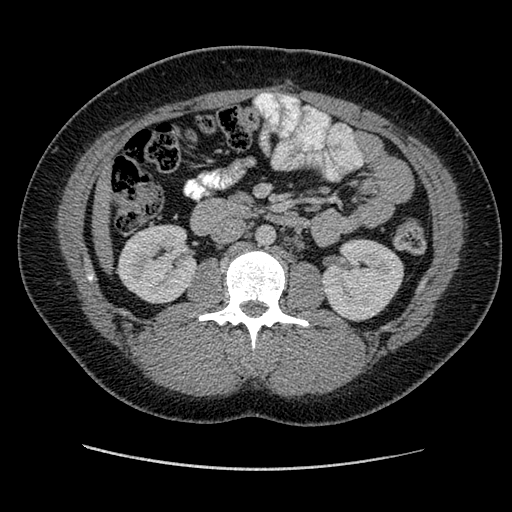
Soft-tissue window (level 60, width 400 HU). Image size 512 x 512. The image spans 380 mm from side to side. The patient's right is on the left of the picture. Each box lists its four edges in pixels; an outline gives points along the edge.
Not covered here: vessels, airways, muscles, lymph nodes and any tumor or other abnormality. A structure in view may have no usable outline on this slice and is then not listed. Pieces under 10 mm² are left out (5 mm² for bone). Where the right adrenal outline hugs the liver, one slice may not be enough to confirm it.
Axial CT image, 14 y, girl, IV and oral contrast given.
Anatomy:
[{"structure": "spinal canal", "location": ["left=243, top=301, right=263, bottom=315"]},
{"structure": "liver", "location": ["left=91, top=164, right=112, bottom=274"]},
{"structure": "pancreas", "location": ["outline (233, 193) (245, 195) (255, 204) (255, 209) (252, 210) (250, 206) (244, 201) (234, 202) (228, 199)"]},
{"structure": "duodenum", "location": ["outline (216, 198) (246, 206) (251, 210) (252, 213) (244, 217) (224, 217) (209, 232) (199, 235) (196, 234) (191, 226) (192, 211) (201, 202)", "left=263, top=213, right=309, bottom=226"]},
{"structure": "small intestine", "location": ["outline (247, 157) (253, 157) (256, 161) (255, 163) (236, 182) (228, 187) (200, 198) (193, 198) (184, 193) (185, 182) (194, 174) (213, 170)", "outline (264, 92) (297, 97) (381, 139) (384, 151) (403, 160) (411, 170) (413, 190) (410, 198) (383, 224) (364, 228) (325, 247) (318, 247) (310, 232) (312, 215) (330, 209) (345, 216) (359, 209) (370, 180) (370, 168) (362, 166) (333, 183) (315, 169) (277, 171) (270, 168) (260, 139) (264, 121) (253, 101) (257, 94)"]},
{"structure": "large intestine", "location": ["outline (232, 105) (252, 105) (257, 112) (258, 125) (251, 132) (251, 142) (246, 149) (239, 151) (226, 140) (222, 131) (212, 129) (183, 149) (173, 171) (159, 170) (153, 161) (148, 162) (145, 165) (147, 169) (163, 190) (163, 206) (140, 227) (122, 233) (116, 225) (116, 211) (111, 202) (113, 161) (121, 147) (144, 128) (168, 122) (191, 128) (196, 115)", "left=393, top=217, right=426, bottom=257"]},
{"structure": "right kidney", "location": ["outline (159, 224) (172, 224) (181, 228) (187, 236) (183, 252) (191, 255) (196, 261) (193, 275) (184, 292) (167, 303) (146, 301) (129, 288) (118, 271) (120, 255) (127, 239) (141, 230)"]},
{"structure": "left kidney", "location": ["outline (351, 240) (368, 240) (381, 244) (395, 254) (403, 266) (401, 282) (389, 300) (373, 316) (361, 321) (349, 321) (339, 316) (327, 299) (323, 286) (325, 273) (341, 262) (341, 248)"]},
{"structure": "bones", "location": ["outline (252, 251) (262, 251) (270, 255) (283, 269) (284, 288) (277, 301) (280, 310) (286, 315) (303, 319) (308, 323) (306, 326) (280, 321) (275, 321) (270, 326) (263, 324) (256, 333) (253, 347) (250, 333) (243, 322) (234, 325) (226, 320) (220, 324) (215, 320) (201, 321) (198, 318) (206, 313) (220, 311) (227, 306) (229, 303) (227, 270) (237, 257) with a hole (256, 298) (267, 304) (269, 308) (259, 317) (249, 317) (239, 305) (241, 302)"]},
{"structure": "skin surface", "location": ["outline (214, 46) (317, 50) (380, 68) (420, 92) (446, 115) (471, 147) (487, 177) (501, 229) (501, 268) (493, 300) (478, 327) (453, 355) (414, 389) (373, 413) (320, 427) (289, 425) (261, 417) (189, 423) (151, 415) (124, 403) (102, 388) (49, 329) (26, 292) (18, 262) (20, 212) (32, 174) (55, 135) (89, 100) (124, 76) (169, 56)"]}]